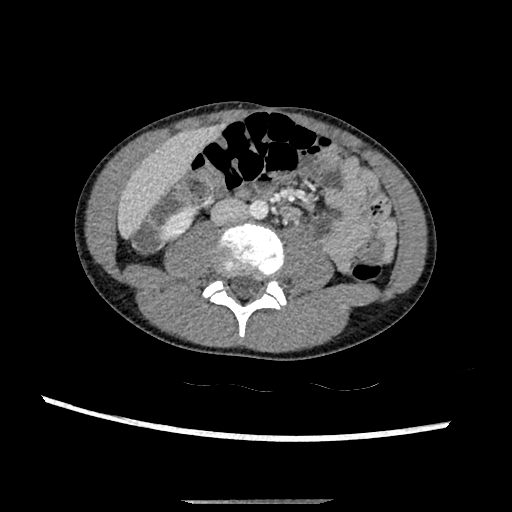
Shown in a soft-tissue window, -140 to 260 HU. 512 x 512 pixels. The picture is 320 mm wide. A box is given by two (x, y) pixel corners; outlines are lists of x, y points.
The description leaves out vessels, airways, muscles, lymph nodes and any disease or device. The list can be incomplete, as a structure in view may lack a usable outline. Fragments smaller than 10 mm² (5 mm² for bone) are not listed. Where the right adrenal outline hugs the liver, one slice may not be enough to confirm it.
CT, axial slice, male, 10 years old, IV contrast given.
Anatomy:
Liver at outline (221, 123) (225, 124) (224, 127) (195, 151) (133, 232) (123, 238) (117, 226) (118, 207) (122, 191) (136, 167) (169, 138) (188, 130). Small intestine: outline (270, 142) (286, 143) (302, 151) (315, 145) (328, 148) (336, 142) (359, 158) (361, 167) (370, 168) (378, 178) (382, 192) (391, 200) (389, 215) (397, 223) (397, 246) (392, 261) (384, 264) (382, 242) (369, 238) (355, 250) (348, 272) (341, 273) (299, 221) (283, 218) (279, 211) (285, 205) (299, 208) (307, 216) (324, 205) (324, 189) (308, 178) (293, 179) (266, 200) (234, 197) (232, 194) (236, 190) (253, 182) (264, 170). The large intestine is at outline (259, 110) (283, 112) (331, 138) (332, 142) (326, 147) (315, 144) (300, 149) (286, 141) (270, 141) (264, 166) (252, 181) (204, 208) (190, 204) (180, 207) (157, 229) (157, 236) (164, 246) (151, 255) (136, 253) (130, 237) (195, 153) (227, 124); (349, 239)-(382, 282). Right kidney: outline (188, 206) (192, 206) (196, 209) (196, 214) (190, 225) (176, 239) (167, 242) (163, 241) (158, 235) (161, 226) (177, 211). Bones at outline (214, 282) (220, 282) (226, 294) (241, 306) (246, 306) (259, 299) (266, 292) (268, 285) (271, 282) (275, 282) (285, 297) (285, 303) (278, 308) (264, 307) (254, 310) (246, 320) (245, 329) (242, 335) (240, 334) (240, 328) (235, 314) (227, 306) (220, 303) (215, 303) (204, 296) (203, 293) (205, 289); (222, 224)-(283, 274). Skin surface at outline (232, 101) (269, 109) (316, 110) (338, 118) (379, 143) (418, 186) (435, 230) (433, 268) (414, 304) (380, 333) (351, 347) (307, 359) (281, 361) (193, 351) (162, 341) (131, 323) (106, 301) (88, 278) (76, 247) (74, 222) (82, 190) (102, 159) (128, 136) (152, 122) (198, 106).